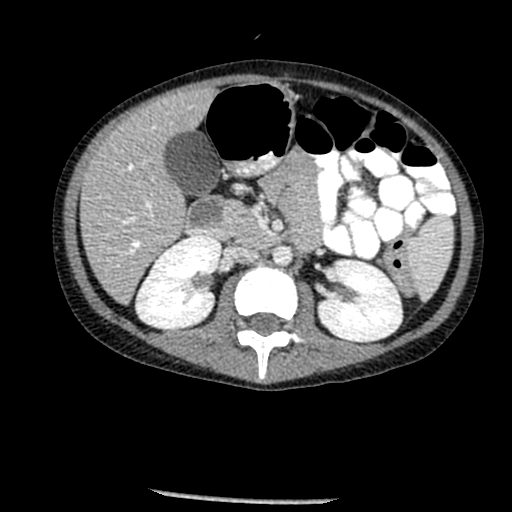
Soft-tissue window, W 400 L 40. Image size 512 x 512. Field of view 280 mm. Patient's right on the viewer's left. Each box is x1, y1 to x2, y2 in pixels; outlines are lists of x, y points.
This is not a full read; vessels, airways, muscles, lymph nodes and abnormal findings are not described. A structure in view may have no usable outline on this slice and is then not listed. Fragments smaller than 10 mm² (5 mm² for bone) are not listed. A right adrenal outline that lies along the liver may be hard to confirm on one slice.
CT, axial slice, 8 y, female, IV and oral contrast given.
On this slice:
| Organ or tissue | Where |
|---|---|
| Liver | outline [203, 81, 212, 81, 218, 89, 201, 120, 196, 126, 167, 137, 162, 146, 165, 172, 183, 195, 183, 228, 148, 264, 135, 286, 130, 303, 124, 305, 103, 287, 86, 255, 79, 201, 84, 173, 102, 141, 123, 118, 153, 100] |
| Right kidney | outline [195, 235, 208, 236, 221, 244, 219, 260, 212, 274, 213, 281, 208, 288, 214, 297, 213, 307, 200, 322, 190, 327, 170, 329, 146, 324, 136, 312, 135, 300, 155, 260, 180, 240] |
| Gallbladder | outline [192, 130, 199, 131, 205, 136, 219, 165, 219, 175, 215, 184, 210, 191, 200, 195, 184, 191, 168, 173, 163, 159, 164, 145, 167, 140, 176, 134] |
| Duodenum | outline [215, 194, 221, 196, 224, 207, 224, 216, 220, 227, 215, 231, 206, 233, 189, 232, 186, 229, 186, 218, 190, 207, 198, 200] |
| Stomach | outline [256, 81, 274, 82, 287, 92, 294, 108, 294, 121, 283, 157, 268, 171, 245, 177, 233, 173, 220, 161, 206, 130, 206, 117, 221, 90] |
| Pancreas | outline [229, 201, 237, 202, 247, 208, 260, 225, 273, 238, 273, 243, 264, 248, 251, 248, 234, 236, 230, 236, 225, 240, 220, 238, 218, 233, 225, 226, 226, 222, 225, 204] |
| Vertebral canal | outline [264, 312, 272, 313, 279, 320, 278, 328, 267, 335, 262, 335, 256, 331, 251, 325, 253, 317, 256, 314] |
| Small bowel | outline [327, 95, 369, 102, 408, 126, 437, 156, 455, 198, 456, 211, 452, 214, 437, 212, 420, 221, 407, 222, 377, 248, 372, 259, 353, 257, 324, 246, 312, 252, 299, 249, 292, 239, 286, 218, 266, 200, 259, 181, 277, 169, 287, 156, 301, 112, 317, 98] |
| Left kidney | outline [341, 258, 367, 262, 381, 269, 397, 288, 402, 301, 403, 317, 389, 335, 371, 342, 353, 342, 333, 334, 321, 323, 317, 306, 330, 293, 333, 264] |
| Large bowel | outline [409, 224, 411, 227, 408, 230, 409, 235, 407, 238, 405, 251, 407, 263, 413, 281, 414, 294, 408, 298, 401, 291, 386, 268, 383, 260, 383, 253, 390, 241, 402, 232] |
| Spleen | outline [436, 215, 447, 215, 452, 220, 452, 251, 436, 288, 431, 296, 426, 301, 423, 301, 412, 274, 408, 257, 408, 242, 430, 218] |
| Bone | outline [259, 266, 276, 269, 286, 274, 292, 280, 295, 287, 297, 304, 290, 318, 281, 317, 269, 311, 257, 311, 249, 315, 238, 312, 234, 296, 238, 283, 248, 272]; outline [246, 330, 251, 330, 260, 336, 264, 337, 269, 336, 275, 332, 284, 331, 289, 335, 295, 334, 299, 338, 299, 340, 296, 341, 292, 337, 290, 337, 284, 346, 274, 345, 269, 351, 265, 373, 264, 376, 261, 378, 259, 376, 258, 355, 256, 351, 250, 345, 241, 344, 238, 339, 238, 333] |
| Body surface (skin) | outline [252, 59, 316, 64, 365, 80, 425, 118, 464, 165, 475, 188, 483, 221, 481, 270, 465, 315, 445, 341, 427, 356, 362, 379, 262, 391, 179, 375, 124, 357, 95, 339, 72, 312, 54, 262, 52, 215, 58, 180, 77, 143, 103, 115, 138, 92, 193, 70] |